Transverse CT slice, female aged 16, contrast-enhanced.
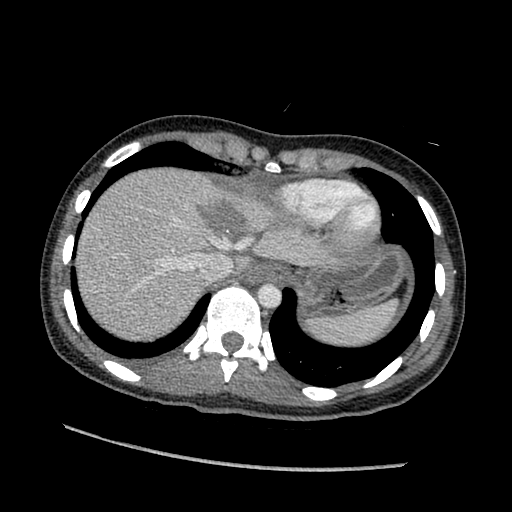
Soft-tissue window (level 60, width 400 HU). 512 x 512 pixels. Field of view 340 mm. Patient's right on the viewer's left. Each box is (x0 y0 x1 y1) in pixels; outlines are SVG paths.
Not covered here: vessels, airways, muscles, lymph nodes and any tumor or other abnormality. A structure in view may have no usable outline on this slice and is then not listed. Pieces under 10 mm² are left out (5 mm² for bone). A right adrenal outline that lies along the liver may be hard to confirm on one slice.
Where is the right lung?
Outline M74 279L83 306L94 322L110 335L127 342L151 343L165 337L189 316L196 304L204 296L208 297V301L198 325L180 344L149 357H122L100 347L84 331L78 320L74 304L72 292Z; outline M172 141L181 142L205 154L209 158L210 166L204 170H196L171 165H160L130 171L110 184L98 196L89 210L84 213L93 192L110 169L149 146Z.
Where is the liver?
Outline M150 168H180L211 176L251 198L282 225L307 233L334 251L351 256L353 263L340 270L252 255L235 275L207 286L180 322L164 335L149 340L117 336L102 327L84 303L76 269L78 242L84 223L99 198L124 176Z.
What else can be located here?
Spinal canal: (221 331 243 350)
Esophagus: (250 261 287 286)
Left lung: outline M363 168L394 180L421 209L431 231L433 292L417 332L386 365L368 377L336 385H317L293 375L274 350L270 321L281 306L286 289L295 297L293 317L299 331L316 344L339 350L368 348L387 338L406 315L416 291L414 260L403 243L385 239L382 207L361 173Z
Heart: outline M318 176L353 180L373 195L380 209V228L370 243L353 251L339 250L321 228L297 223L274 207L271 192L276 185Z
Stomach: outline M388 249L401 254L405 267L399 283L385 297L366 307L337 313L311 314L304 309L302 289L297 278L299 270L319 267L340 273Z
Spleen: outline M394 298H398L399 302L391 322L377 337L367 343L353 346L329 344L315 338L306 328L304 321L307 318L348 314L371 308Z
Bones: (62 235 73 263); outline M67 289L71 294L76 315V323L79 330H77L71 323L64 304L63 294Z; (75 190 89 212); outline M107 360L113 361L126 367L139 376V379L136 381H130L118 377L104 365V362Z; outline M135 142L139 145L136 151L111 166L105 165L106 161L111 155L119 149Z; outline M230 287L241 288L249 294L258 310L261 332L266 331L269 334L274 358L267 361L265 369H260L259 363L253 358L233 355L244 342L243 336L233 330L221 336V344L227 352L225 356L219 352L205 351L203 347L207 338L199 346L198 356L195 359H190V353L184 351L200 326L206 325L208 307L213 296Z with a hole M260 342L264 348L263 356L257 348Z; outline M223 359L227 361L235 360L238 364L227 381L224 379V372L221 367V361Z; (266 162 279 171); (302 387 336 400); outline M399 357L402 361L399 367L390 376L378 384L370 387H364L384 368Z; outline M419 196L427 202L435 214L440 227V232L438 234L435 233L430 226L418 200Z; outline M430 310H432L434 313V321L425 339L421 341L420 329L424 319Z; (435 263 445 295)
Skin surface: outline M176 114L211 116L276 134H347L366 138L403 154L437 182L451 203L461 235L465 258V309L453 353L427 386L403 403L368 415L291 423L245 415H214L187 407L141 401L86 378L60 357L46 333L40 303L42 253L60 199L82 166L111 139L142 122Z